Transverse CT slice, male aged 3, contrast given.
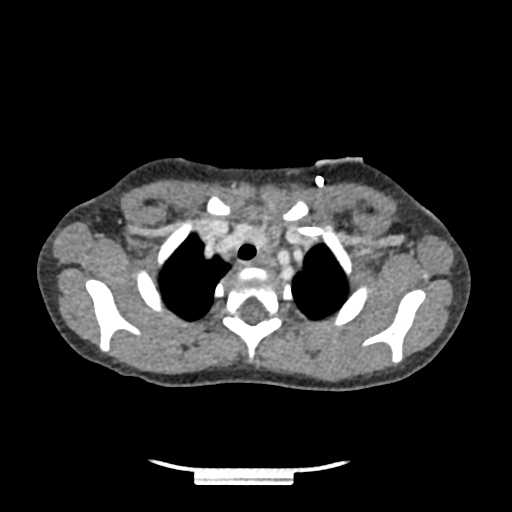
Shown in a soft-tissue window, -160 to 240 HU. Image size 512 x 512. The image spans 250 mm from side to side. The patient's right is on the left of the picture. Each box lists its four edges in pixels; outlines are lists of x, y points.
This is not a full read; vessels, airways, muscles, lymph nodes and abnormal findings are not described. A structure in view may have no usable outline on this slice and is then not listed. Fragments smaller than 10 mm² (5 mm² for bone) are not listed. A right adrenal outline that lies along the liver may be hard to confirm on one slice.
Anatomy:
| Label | Position |
|---|---|
| Vertebral canal | outline (251, 296) (258, 299) (265, 310) (264, 316) (253, 325) (246, 323) (241, 318) (238, 310) (240, 304) |
| Right lung | outline (193, 232) (203, 242) (207, 256) (217, 254) (231, 267) (216, 285) (209, 311) (199, 319) (187, 321) (178, 317) (164, 304) (158, 289) (157, 273) (177, 247) |
| Left lung | outline (317, 246) (324, 246) (330, 252) (343, 273) (347, 291) (342, 303) (337, 308) (322, 317) (309, 317) (298, 306) (292, 292) (292, 285) (294, 279) (305, 269) (304, 260) (307, 254) |
| Esophagus | left=248, top=250, right=274, bottom=267 |
| Bone | outline (90, 280) (101, 282) (107, 287) (111, 293) (118, 313) (136, 329) (136, 332) (123, 328) (117, 329) (111, 335) (107, 349) (103, 349) (100, 345) (100, 326) (94, 310) (93, 300) (86, 288) (86, 284); outline (141, 273) (145, 273) (149, 277) (157, 292) (159, 298) (159, 307) (157, 309) (151, 307) (144, 300) (140, 293) (138, 288) (138, 276); outline (185, 224) (188, 224) (190, 226) (190, 229) (185, 237) (163, 260) (160, 261) (158, 256) (163, 245) (175, 231); left=208, top=198, right=228, bottom=215; left=216, top=286, right=223, bottom=295; outline (229, 317) (236, 317) (250, 326) (254, 326) (263, 321) (276, 318) (279, 321) (279, 326) (264, 336) (257, 343) (251, 353) (245, 341) (225, 324) (225, 319); outline (249, 289) (268, 289) (272, 291) (277, 300) (277, 308) (275, 311) (270, 312) (264, 304) (254, 295) (248, 296) (239, 304) (234, 311) (230, 311) (228, 308) (228, 297) (230, 293) (234, 291) (241, 292); left=240, top=268, right=265, bottom=279; left=284, top=287, right=290, bottom=298; left=285, top=202, right=307, bottom=219; left=324, top=234, right=350, bottom=271; outline (360, 289) (363, 289) (365, 291) (365, 299) (360, 310) (354, 317) (345, 323) (338, 324) (336, 320) (342, 307) (350, 297); outline (415, 290) (421, 291) (424, 294) (424, 298) (415, 311) (411, 324) (403, 337) (401, 345) (401, 357) (399, 360) (395, 361) (392, 357) (392, 349) (386, 342) (377, 341) (373, 343) (366, 343) (366, 341) (369, 338) (387, 329) (393, 323) (402, 299) (407, 294) |
| Body surface (skin) | outline (162, 158) (185, 158) (237, 168) (318, 168) (330, 164) (374, 166) (434, 214) (465, 257) (469, 269) (469, 295) (453, 334) (441, 350) (414, 373) (392, 383) (351, 391) (311, 391) (239, 382) (168, 387) (118, 373) (87, 359) (68, 344) (46, 308) (38, 283) (40, 252) (50, 233) (73, 208) (103, 192) (135, 168) |